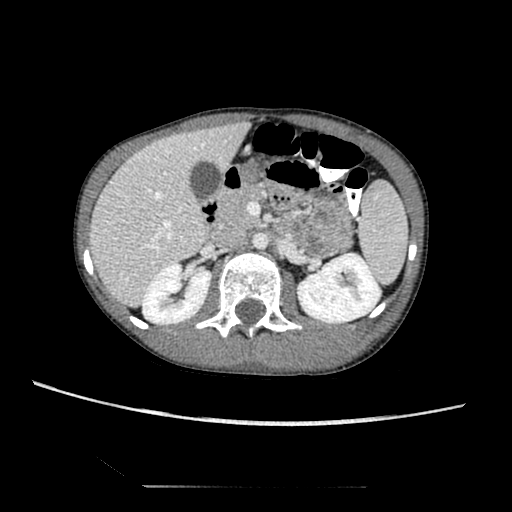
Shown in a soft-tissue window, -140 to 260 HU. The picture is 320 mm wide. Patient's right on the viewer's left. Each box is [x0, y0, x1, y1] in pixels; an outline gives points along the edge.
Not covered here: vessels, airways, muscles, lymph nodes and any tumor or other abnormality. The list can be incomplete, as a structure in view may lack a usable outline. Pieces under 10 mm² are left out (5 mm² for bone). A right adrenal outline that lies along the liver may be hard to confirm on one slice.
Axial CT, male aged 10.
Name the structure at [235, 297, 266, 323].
Spinal canal.
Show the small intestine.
Outline 286,158 310,165 323,185 341,180 347,212 354,229 351,247 328,257 309,254 301,247 289,219 277,213 269,204 263,176 264,165.
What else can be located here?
Liver: outline 244,121 250,124 223,169 206,159 198,160 190,168 189,185 203,227 200,248 160,267 144,284 137,306 119,301 100,276 90,249 92,214 110,178 127,159 150,142 174,134
Right kidney: outline 175,262 181,266 179,277 181,286 171,292 166,301 173,304 179,300 188,287 190,277 203,265 206,265 210,272 205,299 198,311 183,321 171,324 153,323 146,319 142,313 141,299 143,291 156,273
Gallbladder: [190, 161, 221, 203]
Duodenum: outline 232,165 237,165 239,167 241,175 248,183 246,186 232,193 226,198 223,206 225,219 217,229 213,238 209,242 206,242 206,225 200,207 218,191 227,169
Pancreas: [225, 183, 261, 229]
Stomach: [241, 156, 262, 181]
Large intestine: outline 266,120 287,122 338,136 355,143 365,152 361,165 368,169 369,178 361,193 357,217 350,211 348,195 340,178 323,182 319,171 301,157 272,157 253,150 251,138 254,129
Left kidney: outline 349,251 362,257 375,278 381,291 377,303 368,313 343,323 327,323 309,315 298,300 298,284 326,263
Spleen: outline 376,179 385,180 394,188 403,205 408,228 406,252 401,268 391,281 383,285 375,277 359,240 359,229 363,217 362,198 367,188
Bones: [83, 250, 93, 273]; [130, 316, 147, 329]; outline 247,253 257,254 274,263 280,279 279,311 289,322 301,328 277,331 263,325 257,327 255,325 265,315 266,307 260,299 249,294 235,305 234,313 240,322 233,325 224,337 214,326 196,327 198,323 212,318 220,310 219,285 227,261; [370, 303, 385, 317]; [408, 244, 416, 259]
Skin surface: outline 233,106 304,108 351,120 394,146 421,180 429,216 427,255 421,283 393,335 375,353 349,369 327,375 271,377 207,373 168,363 146,351 120,329 97,305 80,277 73,249 74,213 80,188 97,160 117,143 146,130 205,110